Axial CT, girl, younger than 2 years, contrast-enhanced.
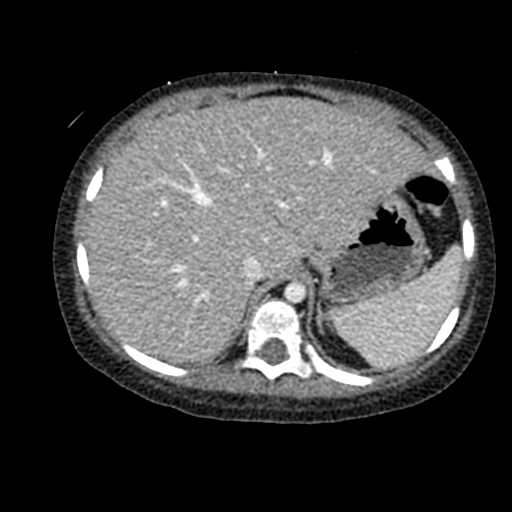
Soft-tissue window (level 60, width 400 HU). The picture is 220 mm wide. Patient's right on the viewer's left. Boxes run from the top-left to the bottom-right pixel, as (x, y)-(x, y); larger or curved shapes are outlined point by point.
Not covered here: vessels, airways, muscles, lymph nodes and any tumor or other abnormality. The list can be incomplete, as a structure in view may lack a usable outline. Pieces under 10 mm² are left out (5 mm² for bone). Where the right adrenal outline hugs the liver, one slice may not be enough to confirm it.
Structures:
[{"structure": "spinal canal", "location": ["outline (270, 337) (278, 338) (286, 343) (288, 348) (288, 356) (285, 360) (275, 364) (269, 364) (262, 357) (260, 352) (261, 344) (263, 341)"]},
{"structure": "esophagus", "location": ["(308, 250)-(329, 272)"]},
{"structure": "liver", "location": ["outline (266, 97) (305, 98) (351, 112) (409, 136) (428, 154) (430, 162) (374, 196) (336, 247) (314, 244) (300, 257) (301, 268) (297, 272) (287, 277) (266, 275) (258, 279) (251, 288) (238, 325) (212, 356) (182, 360) (144, 351) (128, 340) (108, 318) (96, 292) (88, 258) (92, 210) (108, 170) (125, 146) (163, 118)"]},
{"structure": "spleen", "location": ["outline (455, 244) (459, 245) (461, 252) (455, 293) (422, 351) (385, 365) (373, 365) (339, 334) (330, 315) (331, 309) (349, 307) (412, 282) (427, 273)"]},
{"structure": "stomach", "location": ["outline (389, 190) (395, 190) (403, 197) (415, 217) (429, 250) (427, 260) (414, 275) (378, 293) (340, 301) (322, 299) (318, 290) (329, 260) (368, 206)"]},
{"structure": "large intestine", "location": ["outline (422, 174) (435, 175) (443, 180) (450, 188) (450, 193) (445, 204) (439, 209) (430, 209) (419, 204) (408, 192) (404, 190) (402, 186) (402, 183) (405, 180)"]},
{"structure": "left adrenal gland", "location": ["(314, 278)-(324, 335)"]},
{"structure": "skeleton", "location": ["(77, 244)-(89, 283)", "(86, 169)-(102, 200)", "outline (125, 345) (128, 345) (160, 362) (175, 368) (179, 368) (185, 371) (185, 373) (181, 375) (169, 375) (153, 370) (134, 359) (126, 351) (124, 347)", "outline (272, 301) (283, 302) (291, 307) (297, 317) (298, 328) (295, 333) (300, 339) (298, 344) (299, 356) (301, 361) (307, 364) (311, 370) (307, 376) (302, 376) (292, 371) (284, 371) (271, 379) (260, 369) (243, 365) (250, 356) (263, 360) (271, 366) (280, 364) (290, 357) (285, 342) (277, 336) (268, 337) (251, 354) (249, 352) (249, 331) (255, 328) (252, 322) (256, 312) (264, 304)", "outline (308, 345) (312, 347) (319, 358) (333, 368) (369, 378) (371, 382) (364, 385) (346, 384) (332, 379) (323, 373) (317, 371) (312, 361) (311, 355) (307, 351)", "outline (455, 308) (457, 308) (458, 312) (451, 331) (437, 347) (428, 351) (427, 350) (435, 339) (442, 324) (451, 311)", "(435, 158)-(454, 181)", "(463, 220)-(473, 257)"]},
{"structure": "outer skin contour", "location": ["outline (220, 71) (312, 74) (384, 86) (426, 107) (460, 142) (477, 172) (489, 209) (495, 245) (495, 289) (479, 346) (466, 368) (445, 389) (410, 407) (348, 421) (288, 424) (207, 419) (132, 393) (91, 366) (76, 350) (58, 304) (52, 246) (58, 205) (77, 158) (103, 124) (145, 92) (181, 78)"]}]